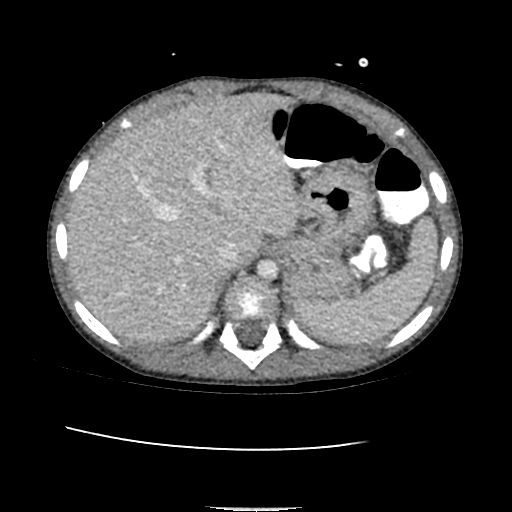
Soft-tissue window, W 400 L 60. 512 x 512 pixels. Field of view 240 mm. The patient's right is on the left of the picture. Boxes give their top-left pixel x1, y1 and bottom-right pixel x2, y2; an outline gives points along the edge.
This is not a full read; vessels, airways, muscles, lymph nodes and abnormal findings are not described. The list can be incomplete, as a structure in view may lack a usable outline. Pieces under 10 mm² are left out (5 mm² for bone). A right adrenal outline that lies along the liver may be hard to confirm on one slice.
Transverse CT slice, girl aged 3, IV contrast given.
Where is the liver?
Outline [245, 93, 266, 93, 295, 100, 291, 104, 274, 107, 267, 118, 270, 137, 295, 187, 296, 220, 292, 230, 282, 236, 263, 233, 257, 248, 219, 277, 207, 314, 190, 334, 166, 341, 141, 341, 119, 335, 106, 326, 81, 298, 70, 269, 68, 223, 84, 175, 98, 154, 129, 130, 177, 108].
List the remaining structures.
Spinal canal: x1=237 y1=319 x2=263 y2=344
Esophagus: x1=260 y1=239 x2=287 y2=255
Large intestine: outline [303, 102, 334, 106, 411, 156, 419, 166, 427, 188, 427, 209, 403, 225, 384, 221, 373, 183, 374, 167, 370, 164, 343, 161, 305, 169, 288, 164, 270, 131, 270, 115, 276, 108]; x1=348 y1=234 x2=388 y2=279
Stomach: outline [342, 168, 355, 170, 366, 178, 373, 190, 375, 204, 374, 219, 365, 234, 334, 251, 351, 270, 353, 286, 338, 297, 293, 297, 288, 292, 293, 270, 286, 255, 288, 240, 311, 234, 319, 228, 316, 216, 300, 216, 300, 191, 311, 177]
Spleen: outline [424, 216, 431, 217, 436, 226, 434, 274, 420, 303, 399, 326, 372, 341, 337, 344, 314, 334, 300, 321, 292, 306, 293, 301, 357, 296, 399, 270, 408, 259, 413, 229]
Bones: x1=56 y1=224 x2=67 y2=257; x1=70 y1=160 x2=87 y2=190; outline [76, 302, 79, 302, 102, 324, 117, 342, 112, 343, 102, 338, 90, 329, 78, 314, 75, 307]; x1=195 y1=323 x2=212 y2=341; outline [228, 323, 231, 325, 231, 328, 237, 340, 237, 346, 242, 350, 256, 351, 261, 349, 264, 345, 263, 339, 271, 324, 273, 324, 276, 327, 281, 340, 278, 346, 273, 351, 265, 356, 253, 368, 250, 368, 235, 354, 229, 351, 220, 340, 224, 328]; x1=239 y1=293 x2=260 y2=314; x1=288 y1=321 x2=317 y2=348; outline [427, 307, 431, 308, 431, 312, 424, 323, 414, 333, 403, 341, 394, 345, 390, 345, 395, 335]; x1=430 y1=172 x2=446 y2=202; x1=440 y1=238 x2=453 y2=269
Skin surface: outline [199, 76, 315, 77, 341, 82, 390, 107, 426, 143, 443, 168, 455, 195, 461, 222, 462, 255, 457, 285, 447, 309, 429, 334, 410, 351, 380, 369, 350, 379, 283, 387, 196, 385, 135, 373, 101, 353, 75, 329, 56, 296, 48, 268, 48, 221, 60, 182, 83, 145, 120, 109, 144, 94]